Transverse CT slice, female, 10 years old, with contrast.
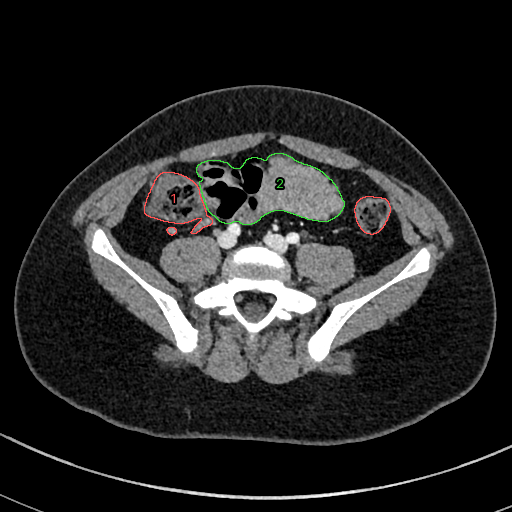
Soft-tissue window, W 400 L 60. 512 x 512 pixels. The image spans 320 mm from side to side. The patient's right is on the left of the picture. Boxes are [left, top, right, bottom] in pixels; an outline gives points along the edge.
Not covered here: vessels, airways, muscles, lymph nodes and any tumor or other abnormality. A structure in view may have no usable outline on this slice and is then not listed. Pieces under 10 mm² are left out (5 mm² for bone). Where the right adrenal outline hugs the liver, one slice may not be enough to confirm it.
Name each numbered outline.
1: large bowel
2: small bowel
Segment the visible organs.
Large bowel: outline 162,172 181,174 197,185 206,214 212,219 210,225 203,227 196,233 191,233 200,218 184,223 174,223 150,217 144,213 144,205 148,193 154,180; [166, 227, 176, 235]; outline 365,196 385,198 390,206 390,212 385,224 378,232 373,234 364,232 358,225 355,217 354,208 356,202 360,198; area 15.0 cm². Small bowel: outline 274,153 286,154 315,167 331,179 344,201 340,213 328,221 318,221 274,210 254,223 242,224 238,221 221,222 208,211 199,185 202,178 196,172 198,164 220,160 239,168 248,158 265,160; area 30.4 cm². The bone is at outline 99,229 105,234 118,257 134,273 152,287 171,296 176,301 185,318 191,326 197,330 196,346 191,351 184,352 178,347 174,333 164,313 149,292 122,267 93,250 93,236; outline 235,277 252,280 278,280 286,288 302,292 313,298 315,306 304,313 289,311 288,313 291,316 289,319 275,316 258,331 251,332 233,314 221,314 219,311 224,306 204,308 195,302 194,297 200,292 222,282 227,283 228,280 with a hole 253,288 271,292 277,298 269,313 257,323 247,322 236,309 233,300 233,295 237,291; outline 254,246 263,247 275,252 282,259 284,265 282,267 276,268 273,266 269,266 267,264 249,262 237,264 234,262 234,255 238,251 243,248; outline 423,248 427,250 430,256 428,268 425,271 389,285 359,307 338,330 330,344 327,354 320,361 316,361 308,351 308,342 328,319 334,307 343,302 365,296 386,284 402,271. The body surface (skin) is at outline 250,84 314,90 372,112 424,156 463,207 487,260 495,296 496,320 493,344 483,373 453,403 387,435 338,445 245,439 172,439 126,431 82,411 47,389 28,367 18,342 14,319 16,279 34,234 60,193 95,159 156,112 196,94.